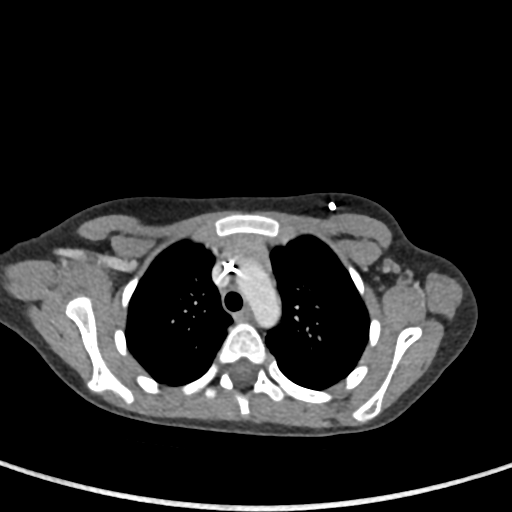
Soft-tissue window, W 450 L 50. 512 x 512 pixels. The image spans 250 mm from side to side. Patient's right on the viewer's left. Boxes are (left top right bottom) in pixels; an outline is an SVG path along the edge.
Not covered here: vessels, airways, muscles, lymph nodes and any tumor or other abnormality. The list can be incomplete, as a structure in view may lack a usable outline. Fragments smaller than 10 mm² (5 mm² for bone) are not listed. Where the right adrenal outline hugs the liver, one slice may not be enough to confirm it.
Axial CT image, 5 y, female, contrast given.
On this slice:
Right lung: outline M179 242L202 246L213 257L209 277L219 295V305L230 322L204 372L186 383L171 385L157 381L134 356L126 340V330L130 301L140 281L152 263Z. Thymus: outline M237 235H254L260 237L263 240L270 265L269 271L265 269L262 262L258 258L252 255H226L223 252L221 245L222 240L224 238Z. Spinal canal at (230 358 255 387). The esophagus is at (234 309 251 323). The left lung is at outline M302 236L316 238L336 256L349 275L369 320L367 340L353 368L344 377L321 389L305 387L287 377L266 344L268 332L282 322V297L270 255L274 249L285 247Z. Bones at outline M80 297L87 298L91 304L95 321L96 342L101 358L113 376L131 393L132 400L130 402L111 389L96 391L89 386L94 371L92 360L83 343L78 326L66 313L68 304Z; (115 331 125 353); (122 280 136 303); (138 376 157 393); (184 368 215 393); (216 216 277 235); (220 324 264 362); (221 375 231 388); (238 397 248 413); outline M273 363L276 365L279 371L294 384L309 390L323 392L328 396V399L320 403H313L298 399L288 393H284L280 399L276 400L263 391H256L254 386L258 379V375L261 372L264 373L271 382L274 384L276 383V381L270 375V366Z; (347 366 366 388); (350 270 363 290); outline M407 328H418L421 334L415 341L406 348L395 366L381 399L379 410L373 416L366 419L356 418L354 415L355 412L376 393L386 380L394 360V353L398 337L400 333Z; (370 321 379 343). Skin surface: outline M321 192L352 194L381 206L412 241L452 263L466 279L475 300V326L464 348L410 407L380 427L335 436L281 437L180 428L123 417L80 396L30 345L1 326V250L35 236L86 208L140 196L270 197Z.